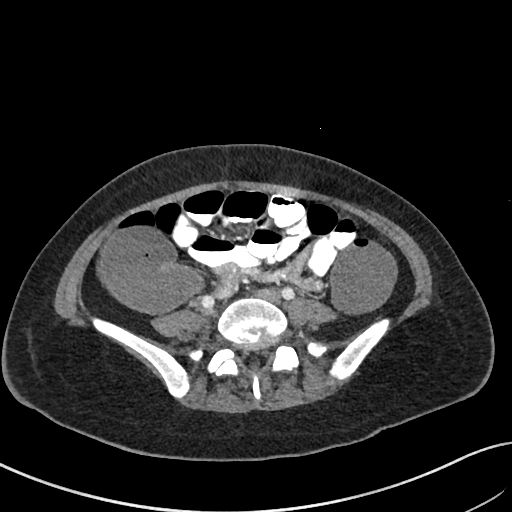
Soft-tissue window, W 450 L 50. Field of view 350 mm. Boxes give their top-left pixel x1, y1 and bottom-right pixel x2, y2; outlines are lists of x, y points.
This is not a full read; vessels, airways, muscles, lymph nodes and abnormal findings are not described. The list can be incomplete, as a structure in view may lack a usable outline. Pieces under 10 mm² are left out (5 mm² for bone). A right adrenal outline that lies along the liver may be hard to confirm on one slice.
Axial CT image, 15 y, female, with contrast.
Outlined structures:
[{"structure": "small intestine", "location": ["outline [208, 189, 225, 192, 258, 190, 325, 202, 341, 216, 351, 216, 358, 232, 335, 256, 323, 277, 324, 288, 319, 293, 287, 282, 259, 283, 246, 277, 241, 280, 234, 296, 220, 299, 212, 294, 217, 277, 172, 237, 183, 211, 183, 199]"], "area": "about 66.5 cm² on this slice"},
{"structure": "large intestine", "location": ["outline [168, 202, 179, 203, 181, 212, 171, 235, 161, 233, 175, 249, 176, 262, 198, 272, 205, 286, 201, 293, 196, 293, 169, 312, 136, 311, 117, 300, 99, 281, 96, 273, 98, 253, 124, 217]", "outline [359, 236, 373, 240, 390, 252, 397, 262, 398, 275, 392, 292, 379, 307, 358, 315, 345, 315, 332, 304, 330, 271, 340, 252]"], "area": "about 56.1 cm² on this slice"},
{"structure": "skeleton", "location": ["outline [94, 320, 100, 320, 117, 326, 169, 354, 185, 372, 189, 385, 187, 391, 180, 397, 173, 395, 169, 391, 162, 375, 147, 358, 123, 342, 100, 331, 95, 326]", "x1=190 y1=350 x2=201 y2=360", "outline [223, 349, 229, 349, 233, 352, 232, 359, 237, 368, 237, 372, 235, 374, 223, 373, 217, 375, 215, 372, 210, 371, 208, 369, 209, 363, 215, 353]", "outline [250, 298, 264, 300, 276, 307, 285, 317, 285, 328, 276, 335, 270, 334, 260, 337, 252, 343, 237, 343, 222, 334, 218, 328, 218, 322, 224, 311, 231, 304]", "x1=253 y1=376 x2=259 y2=398", "outline [280, 346, 288, 346, 294, 350, 298, 360, 298, 363, 295, 367, 289, 370, 275, 370, 273, 368, 273, 362, 276, 357, 276, 350]", "x1=308 y1=343 x2=325 y2=356", "outline [383, 320, 387, 320, 388, 322, 385, 331, 363, 357, 356, 368, 349, 375, 341, 379, 333, 375, 331, 373, 331, 370, 338, 357, 345, 349, 368, 328]"]},
{"structure": "outer skin contour", "location": ["outline [212, 144, 269, 144, 334, 160, 384, 185, 428, 218, 454, 251, 489, 317, 493, 332, 493, 363, 482, 387, 461, 401, 355, 443, 309, 455, 258, 461, 189, 461, 140, 455, 64, 427, 20, 402, 1, 378, 1, 337, 24, 277, 44, 246, 88, 198, 129, 168, 166, 152]"]}]